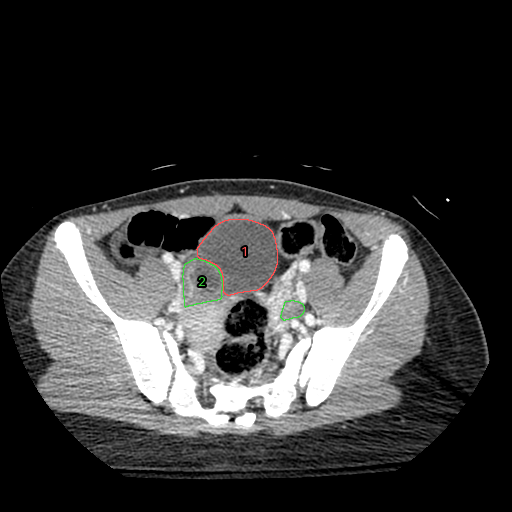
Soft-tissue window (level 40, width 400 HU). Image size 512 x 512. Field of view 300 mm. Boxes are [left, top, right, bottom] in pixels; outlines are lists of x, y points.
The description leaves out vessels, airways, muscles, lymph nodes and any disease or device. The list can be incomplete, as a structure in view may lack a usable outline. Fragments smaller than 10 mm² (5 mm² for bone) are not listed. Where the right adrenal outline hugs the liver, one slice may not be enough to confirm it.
Pediatric CT, axial slice, 13 y, female, IV contrast given.
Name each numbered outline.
1: urinary bladder
2: gonads (ovaries)
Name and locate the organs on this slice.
Small intestine: outline 146,208 163,210 178,218 210,216 214,223 198,242 190,257 182,258 167,250 155,258 144,259 137,264 135,263 138,258 136,247 126,238 122,238 117,243 117,258 114,259 109,249 110,237 133,214. Large intestine: [118, 239, 136, 262]; [223, 291, 276, 337]; outline 324,213 332,214 338,218 343,227 354,238 357,244 357,252 350,265 345,266 327,258 317,249 296,258 288,258 280,253 276,236 277,229 281,224 296,219 311,219. The uterus and cervix are at [179, 301, 230, 351]. The gonads (ovaries) are at [182, 258, 222, 307]; [280, 300, 304, 320]. Urinary bladder: outline 228,219 252,220 265,225 273,233 277,264 268,281 257,290 225,294 220,269 197,256 197,247 211,229. The rectum is at [213, 336, 270, 377]. Skeleton: outline 64,222 71,222 78,229 92,277 110,309 122,319 149,323 158,330 164,345 164,330 175,341 180,360 196,383 195,397 203,409 212,409 216,403 210,391 212,386 220,383 225,386 236,381 239,386 254,388 272,383 301,339 311,339 326,326 352,325 370,301 382,248 390,235 396,234 403,240 407,259 389,295 361,332 325,399 310,405 306,400 308,383 301,386 298,378 294,384 295,397 282,414 268,415 264,397 256,395 235,411 217,411 217,414 228,417 227,423 213,426 202,417 181,415 172,406 168,398 176,366 167,346 165,351 172,371 165,399 156,403 139,389 122,345 113,335 119,338 114,323 86,295 65,256 56,247 54,234; [235, 413, 255, 428]. Outer skin contour at outline 204,178 290,180 348,196 402,216 438,252 477,311 489,358 461,408 415,456 396,469 377,473 273,479 129,477 85,447 48,406 20,356 6,314 1,274 9,260 42,225 61,212 165,184.